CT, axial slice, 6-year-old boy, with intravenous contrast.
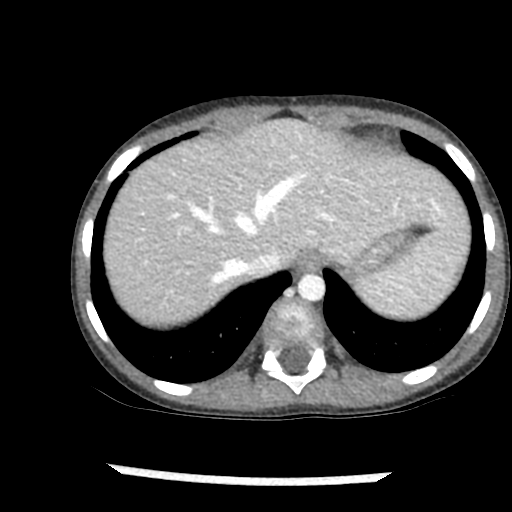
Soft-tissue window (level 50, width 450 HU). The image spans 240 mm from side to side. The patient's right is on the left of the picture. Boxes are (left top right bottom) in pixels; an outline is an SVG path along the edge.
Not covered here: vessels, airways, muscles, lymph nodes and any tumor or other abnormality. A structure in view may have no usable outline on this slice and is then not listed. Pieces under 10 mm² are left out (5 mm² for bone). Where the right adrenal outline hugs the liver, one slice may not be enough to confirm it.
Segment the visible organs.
Spinal canal: outline M292 344L304 347L310 354L309 363L307 367L302 371H286L277 361L279 350Z. Right lung at outline M122 176L123 180L105 214L101 263L113 303L136 326L158 334L181 332L207 318L227 298L247 286L284 273L291 278L269 304L259 326L233 362L206 379L169 381L143 371L116 346L98 314L92 296L94 224L110 187Z; outline M170 142L171 143L167 146L153 152L133 166L134 162L144 154L160 145Z. The left lung is at outline M405 132L442 150L467 179L481 215L485 266L481 296L459 338L442 355L424 365L402 371H383L359 361L330 328L324 316L325 271L336 274L353 297L374 316L397 324H415L433 316L454 295L466 273L474 238L472 218L464 196L438 166L408 150L402 138Z. Esophagus: outline M303 247L316 249L324 254L325 262L319 269L307 271L300 269L296 266L293 261V258L296 252Z. Liver: outline M275 118L295 119L351 136L379 139L437 169L458 192L467 216L469 246L459 278L458 255L444 232L426 225H403L370 244L350 266L315 247L303 245L287 258L275 252L248 258L225 257L211 279L214 285L239 276L252 279L240 281L202 312L176 325L154 328L132 318L113 295L103 255L108 220L124 182L150 159L192 138L208 132H230Z. The spleen is at outline M430 232L441 233L455 253L457 276L450 292L432 310L416 318L390 317L369 307L355 291V282L399 259Z. Stomach: outline M397 228H408L418 236L409 249L389 263L362 275L356 274L352 270V266L359 257L379 239Z. Skeleton: (81 219 92 256); (86 301 107 341); (108 146 140 181); (154 380 191 395); outline M313 345H315L317 348H320L323 351L325 366L316 377L303 386L299 393H296L285 382L271 376L268 373L269 371L262 367L266 352L269 350L273 352L276 351L278 353L275 356V358L282 371L286 375L302 376L308 372L307 366L312 357L311 353L315 350Z; outline M292 306H294L295 310L300 307L307 318V322L305 325H311L305 330L303 334L301 331L305 321L303 319L300 320L293 314L289 317H286L285 315L282 317V312Z; (403 366 436 384); (446 144 474 180); (469 292 490 332); (484 213 495 250). The outer skin contour is at outline M313 94L367 96L411 107L448 129L471 154L489 183L510 229V302L491 348L472 371L453 385L380 415L223 419L177 413L139 396L119 382L94 354L74 307V237L94 182L125 142L167 114L231 96Z.